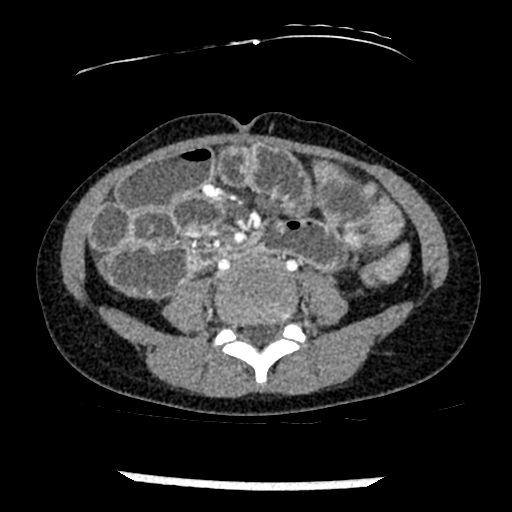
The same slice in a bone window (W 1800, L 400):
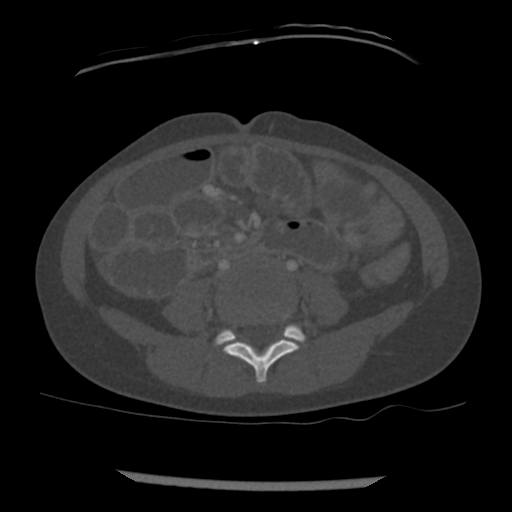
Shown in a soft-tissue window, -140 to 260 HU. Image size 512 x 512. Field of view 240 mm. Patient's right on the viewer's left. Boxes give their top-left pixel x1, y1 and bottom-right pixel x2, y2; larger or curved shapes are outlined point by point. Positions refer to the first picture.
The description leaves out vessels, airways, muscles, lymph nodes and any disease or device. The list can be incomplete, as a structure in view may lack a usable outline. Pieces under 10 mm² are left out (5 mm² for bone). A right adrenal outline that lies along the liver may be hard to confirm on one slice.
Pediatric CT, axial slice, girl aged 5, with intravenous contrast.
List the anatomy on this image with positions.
The small intestine is at outline [256, 144, 285, 150, 304, 164, 312, 160, 337, 164, 352, 177, 375, 184, 402, 214, 404, 226, 401, 234, 379, 254, 365, 247, 353, 251, 347, 264, 333, 272, 321, 270, 294, 255, 256, 251, 218, 257, 158, 298, 127, 295, 105, 279, 97, 266, 98, 255, 90, 245, 88, 227, 95, 211, 113, 200, 114, 188, 120, 179, 147, 162, 182, 150, 205, 146, 217, 153, 233, 145]. The large intestine is at outline [404, 241, 409, 243, 411, 247, 411, 255, 403, 272, 396, 279, 389, 283, 380, 283, 373, 286, 368, 286, 365, 284, 360, 276, 361, 268, 378, 259]. Bones: outline [291, 324, 296, 325, 305, 338, 302, 342, 294, 339, 292, 340, 299, 347, 278, 358, 267, 369, 264, 382, 258, 382, 256, 380, 255, 370, 251, 365, 242, 359, 223, 351, 226, 342, 217, 345, 215, 343, 215, 339, 219, 333, 225, 329, 229, 329, 235, 335, 235, 341, 244, 342, 250, 345, 260, 354, 270, 344, 283, 338, 284, 329]. The skin surface is at outline [201, 113, 239, 119, 283, 113, 334, 126, 402, 165, 438, 192, 467, 229, 480, 272, 480, 297, 475, 320, 453, 359, 424, 381, 388, 395, 309, 412, 263, 417, 210, 415, 149, 403, 109, 390, 74, 368, 50, 336, 40, 305, 36, 266, 44, 235, 74, 190, 112, 157, 170, 120].